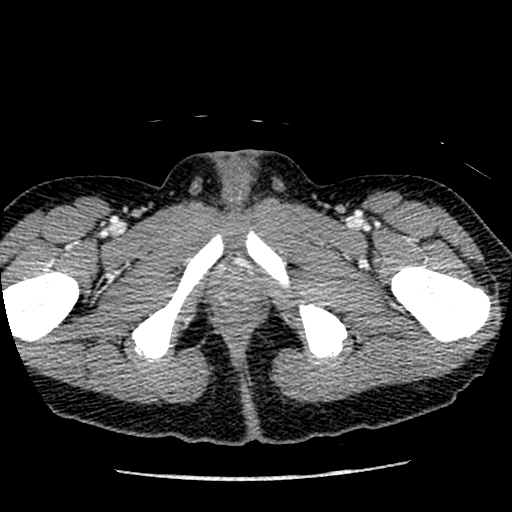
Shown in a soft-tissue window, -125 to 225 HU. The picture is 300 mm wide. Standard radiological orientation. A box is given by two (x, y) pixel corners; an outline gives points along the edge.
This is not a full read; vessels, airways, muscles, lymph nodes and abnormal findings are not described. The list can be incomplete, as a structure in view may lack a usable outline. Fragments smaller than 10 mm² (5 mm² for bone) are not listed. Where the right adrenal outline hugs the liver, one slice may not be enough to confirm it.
Pediatric CT, axial slice, boy aged 14.
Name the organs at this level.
Right proximal femur, prostate, rectum and left proximal femur.
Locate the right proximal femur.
Outline (51, 273) (64, 274) (74, 279) (78, 289) (75, 302) (60, 322) (47, 333) (35, 338) (16, 337) (8, 322) (3, 291) (26, 280).
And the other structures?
Prostate: (211, 258)-(262, 312)
Rectum: (224, 313)-(249, 337)
Left proximal femur: outline (409, 268) (443, 274) (481, 290) (489, 303) (481, 326) (470, 335) (452, 341) (436, 338) (392, 290) (396, 274)
Other bones: outline (217, 235) (221, 238) (223, 248) (221, 254) (182, 301) (173, 322) (169, 347) (165, 353) (158, 358) (152, 358) (144, 355) (142, 351) (137, 352) (135, 350) (135, 340) (132, 337) (134, 330) (169, 303) (172, 298) (171, 295) (177, 290) (184, 275) (189, 263) (187, 260) (191, 259); outline (251, 232) (256, 235) (284, 262) (284, 269) (285, 274) (287, 276) (287, 282) (282, 282) (277, 278) (273, 277) (249, 254) (246, 246) (246, 241) (248, 238) (248, 234); (300, 304)-(346, 357)
Skin surface: outline (244, 149) (283, 154) (321, 183) (369, 174) (408, 174) (430, 178) (457, 193) (510, 246) (510, 298) (491, 355) (481, 373) (450, 404) (380, 429) (286, 445) (237, 446) (121, 435) (62, 417) (49, 406) (23, 362) (1, 303) (1, 214) (7, 206) (27, 189) (48, 180) (109, 175) (153, 183) (191, 155)